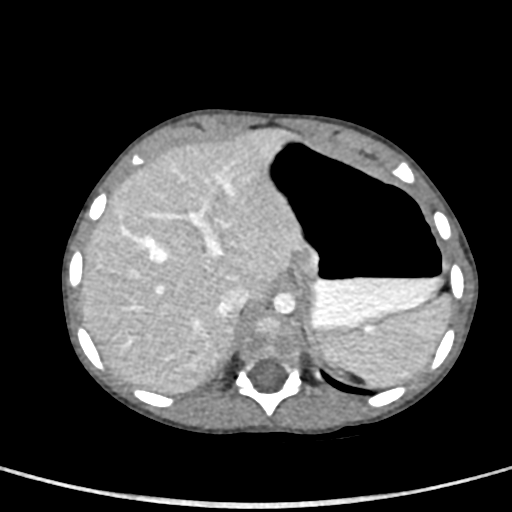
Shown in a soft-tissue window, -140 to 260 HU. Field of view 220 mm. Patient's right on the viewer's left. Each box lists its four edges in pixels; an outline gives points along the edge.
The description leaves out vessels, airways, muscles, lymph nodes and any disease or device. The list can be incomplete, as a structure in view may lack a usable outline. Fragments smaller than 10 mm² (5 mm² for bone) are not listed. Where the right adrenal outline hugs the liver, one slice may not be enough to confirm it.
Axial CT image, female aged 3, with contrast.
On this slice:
Spinal canal: outline (268, 355) (276, 356) (282, 361) (285, 368) (285, 377) (282, 384) (276, 390) (266, 392) (259, 390) (253, 384) (250, 376) (250, 369) (253, 362) (257, 358)
Liver: outline (260, 128) (282, 128) (291, 132) (276, 141) (261, 166) (265, 182) (295, 228) (298, 247) (290, 264) (273, 277) (263, 296) (244, 305) (227, 357) (206, 384) (187, 393) (171, 395) (122, 381) (108, 369) (94, 345) (84, 323) (81, 305) (86, 248) (110, 196) (125, 179) (165, 150)
Spleen: outline (446, 293) (451, 296) (452, 303) (445, 331) (424, 367) (407, 381) (373, 387) (357, 374) (325, 361) (321, 348) (324, 338) (416, 310)
Stomach: outline (287, 136) (301, 138) (324, 152) (400, 184) (420, 201) (448, 262) (445, 281) (434, 297) (405, 311) (334, 333) (322, 335) (313, 330) (309, 317) (310, 294) (304, 274) (296, 262) (300, 250) (298, 230) (290, 212) (264, 175) (268, 157)
Left adrenal gland: outline (302, 308) (305, 309) (308, 326) (319, 350) (319, 359) (317, 359) (314, 356) (309, 344) (303, 326)
Bones: left=70, top=255, right=81, bottom=283; left=78, top=331, right=100, bottom=365; left=90, top=196, right=105, bottom=217; left=137, top=391, right=169, bottom=406; outline (293, 372) (295, 372) (299, 377) (299, 385) (296, 391) (293, 394) (282, 399) (269, 412) (266, 411) (253, 398) (244, 394) (240, 390) (237, 381) (241, 375) (244, 375) (249, 380) (255, 390) (264, 394) (270, 394) (279, 391) (283, 387) (290, 374); left=372, top=388, right=401, bottom=405; left=396, top=165, right=412, bottom=181; left=434, top=333, right=453, bottom=365; left=435, top=214, right=449, bottom=236; left=451, top=268, right=463, bottom=295
Skin surface: outline (208, 108) (313, 114) (352, 122) (398, 146) (439, 191) (457, 219) (471, 251) (477, 272) (477, 301) (469, 331) (455, 362) (418, 401) (380, 421) (319, 435) (210, 435) (171, 427) (137, 413) (103, 389) (80, 362) (64, 317) (62, 262) (68, 238) (88, 195) (108, 167) (141, 134) (180, 114)